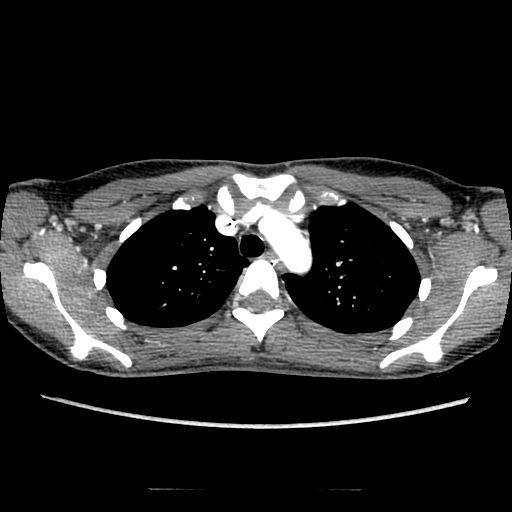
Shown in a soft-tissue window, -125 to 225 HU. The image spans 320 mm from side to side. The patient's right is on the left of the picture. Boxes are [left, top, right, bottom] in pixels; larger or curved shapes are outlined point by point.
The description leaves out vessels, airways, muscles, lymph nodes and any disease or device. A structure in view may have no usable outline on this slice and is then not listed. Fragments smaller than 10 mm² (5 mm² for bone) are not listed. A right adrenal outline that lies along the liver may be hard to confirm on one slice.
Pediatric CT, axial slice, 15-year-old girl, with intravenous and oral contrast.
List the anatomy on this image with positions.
Vertebral canal at outline 256,290 266,292 272,299 271,306 262,313 255,313 251,311 246,305 246,297. Right lung at outline 197,204 204,204 212,210 215,225 222,234 238,237 237,253 249,264 224,306 211,317 174,329 151,329 131,323 108,297 105,286 108,261 119,245 159,211 166,208 189,209. The left lung is at outline 350,204 377,219 399,239 419,276 414,296 399,318 387,327 351,332 329,327 306,314 286,287 286,275 306,278 314,265 310,225 317,211 323,207 341,208. Esophagus: [262, 249, 280, 269]. Bone at outline 39,262 46,265 53,274 59,301 67,314 88,335 126,355 130,360 130,364 128,366 122,363 109,351 96,346 93,346 82,358 79,358 73,354 72,347 75,341 74,332 69,322 56,306 52,293 43,282 28,277 24,273 24,266 26,264 34,264; [94, 270, 105, 288]; [106, 308, 124, 328]; [120, 219, 140, 240]; [174, 199, 188, 208]; outline 223,187 227,189 233,202 233,212 231,214 227,213 218,201 218,192; outline 237,308 242,308 252,314 262,314 271,310 281,310 283,314 266,330 262,338 258,339 254,333 233,314 233,311; outline 236,174 241,174 249,178 258,179 266,179 286,174 291,176 293,180 283,189 275,199 272,200 262,196 249,198 242,192 235,181 234,176; outline 257,260 263,260 267,262 274,270 277,279 277,287 279,291 276,297 273,297 262,288 258,288 246,295 240,293 239,288 247,269 251,264; [289, 192, 303, 211]; outline 479,266 487,269 494,269 497,276 492,282 478,286 468,296 462,311 447,327 440,338 439,346 441,349 441,356 435,361 429,361 421,352 414,351 398,357 383,367 381,366 380,364 386,356 392,352 427,338 452,316 460,303 468,276; [390, 222, 412, 246]; outline 405,318 409,318 411,320 409,328 402,335 396,339 393,339 392,334 395,325; [419, 278, 430, 299]. The body surface (skin) is at outline 341,156 404,162 456,182 487,186 501,193 510,213 510,298 497,337 487,349 445,373 409,381 345,381 259,371 207,371 121,380 60,365 24,337 8,316 1,298 1,213 11,188 18,182 34,178 67,179 116,164 153,158 273,163.